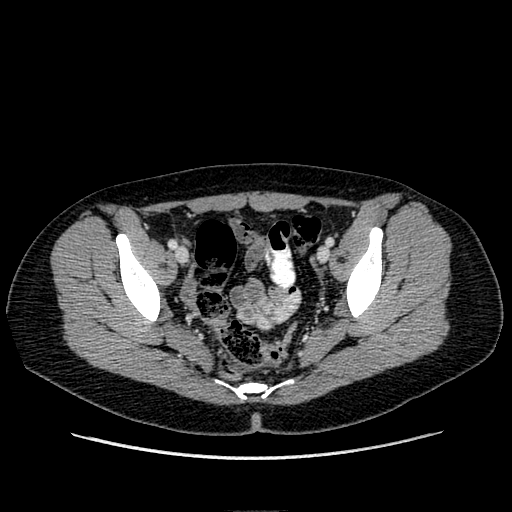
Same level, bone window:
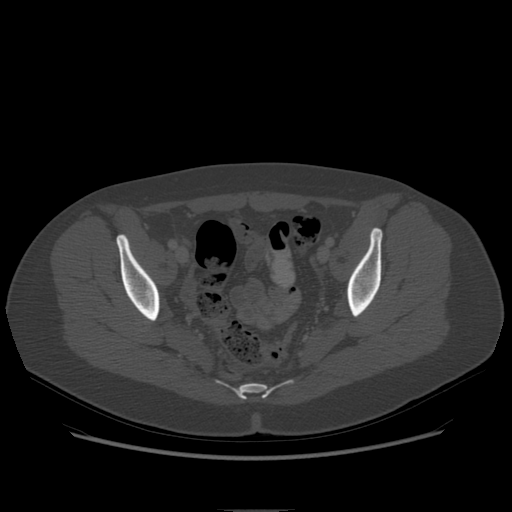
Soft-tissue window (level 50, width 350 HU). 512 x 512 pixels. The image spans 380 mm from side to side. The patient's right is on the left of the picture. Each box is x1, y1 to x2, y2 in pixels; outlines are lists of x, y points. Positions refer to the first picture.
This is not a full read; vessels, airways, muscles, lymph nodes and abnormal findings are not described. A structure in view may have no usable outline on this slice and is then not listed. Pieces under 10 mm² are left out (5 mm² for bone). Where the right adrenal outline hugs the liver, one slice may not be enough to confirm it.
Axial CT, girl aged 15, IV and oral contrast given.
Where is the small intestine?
Outline [237, 209, 241, 211, 245, 222, 255, 230, 264, 232, 280, 218, 289, 224, 289, 248, 295, 264, 301, 301, 294, 313, 274, 328, 258, 328, 244, 322, 237, 315, 229, 294, 232, 288, 247, 281, 246, 252, 251, 247, 250, 243, 238, 243, 229, 222, 230, 214]; about 32.0 cm² on this slice.
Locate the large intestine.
Outline [209, 216, 226, 223, 235, 239, 237, 258, 225, 284, 231, 314, 267, 342, 278, 341, 293, 319, 299, 321, 288, 342, 285, 361, 279, 367, 243, 368, 235, 364, 210, 341, 196, 317, 193, 303, 193, 233, 196, 224]; x1=290 y1=212 x2=322 y2=260; about 43.7 cm² on this slice.
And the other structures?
- Skeleton: outline [119, 234, 124, 234, 127, 237, 133, 255, 147, 271, 156, 285, 160, 298, 160, 307, 154, 321, 143, 316, 130, 301, 125, 292, 121, 279, 120, 259, 116, 243, 116, 237]; outline [216, 380, 219, 380, 230, 387, 236, 389, 242, 384, 246, 383, 264, 384, 269, 389, 287, 380, 293, 380, 293, 382, 287, 384, 285, 383, 276, 387, 264, 398, 261, 396, 265, 393, 265, 391, 262, 390, 258, 392, 244, 392, 243, 394, 246, 398, 242, 399, 232, 389, 221, 383, 217, 383]; outline [374, 227, 377, 227, 382, 231, 380, 286, 371, 303, 355, 317, 352, 315, 347, 302, 347, 284, 353, 269, 367, 251, 369, 233]
- Outer skin contour: outline [263, 162, 320, 166, 388, 178, 459, 214, 480, 240, 501, 295, 501, 326, 489, 355, 465, 373, 384, 415, 347, 427, 304, 435, 250, 433, 219, 437, 161, 429, 91, 405, 42, 379, 27, 367, 8, 318, 8, 294, 26, 251, 56, 216, 80, 199, 109, 186, 192, 168]